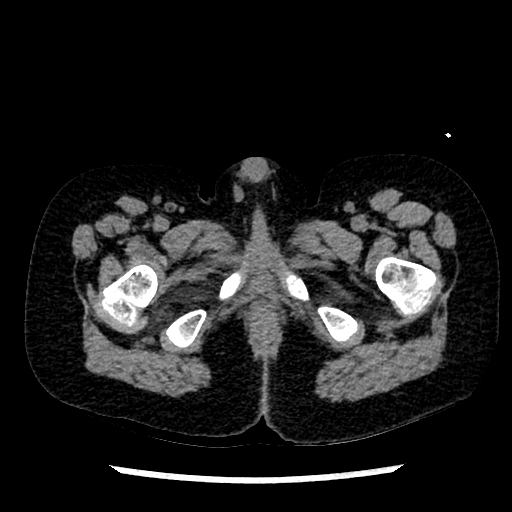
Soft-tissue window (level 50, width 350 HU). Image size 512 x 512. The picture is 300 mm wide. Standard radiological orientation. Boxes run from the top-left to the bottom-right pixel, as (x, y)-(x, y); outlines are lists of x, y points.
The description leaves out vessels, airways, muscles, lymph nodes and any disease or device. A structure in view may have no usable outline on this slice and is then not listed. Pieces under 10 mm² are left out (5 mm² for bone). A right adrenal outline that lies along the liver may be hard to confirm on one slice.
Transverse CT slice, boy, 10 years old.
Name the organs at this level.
Rectum, gonad (testis), right proximal femur and left proximal femur.
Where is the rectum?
Outline (263, 310) (268, 312) (274, 320) (273, 332) (271, 336) (265, 341) (261, 341) (257, 337) (254, 328) (254, 320) (257, 314).
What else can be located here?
- Gonad (testis): (233, 185)-(243, 200)
- Right proximal femur: outline (139, 265) (145, 265) (154, 272) (157, 287) (152, 298) (145, 306) (134, 307) (136, 319) (132, 324) (126, 325) (115, 319) (104, 309) (102, 306) (103, 291) (129, 270)
- Left proximal femur: outline (389, 257) (418, 264) (429, 269) (434, 274) (434, 282) (427, 302) (411, 315) (406, 315) (380, 289) (376, 281) (376, 268) (378, 264) (383, 259)
- Other bones: (110, 317)-(116, 323); outline (198, 310) (202, 310) (205, 313) (205, 316) (193, 340) (188, 345) (182, 347) (175, 344) (167, 334) (167, 330) (169, 327) (182, 316); outline (234, 274) (236, 274) (239, 277) (239, 282) (235, 290) (230, 295) (222, 297) (220, 295) (220, 291) (223, 283); outline (290, 276) (299, 279) (303, 283) (307, 291) (306, 298) (302, 299) (291, 293) (287, 282); outline (320, 308) (334, 308) (344, 312) (355, 321) (357, 325) (355, 331) (346, 339) (335, 339) (329, 332) (318, 311)
- Skin surface: outline (375, 154) (412, 154) (445, 165) (472, 190) (491, 227) (499, 265) (497, 336) (481, 375) (462, 401) (370, 437) (342, 443) (301, 445) (282, 439) (263, 425) (224, 438) (169, 433) (72, 407) (41, 385) (30, 366) (24, 339) (28, 268) (42, 216) (52, 198) (71, 179) (104, 166) (159, 164) (187, 173) (207, 189) (236, 162) (262, 157) (283, 166) (313, 189) (339, 163)